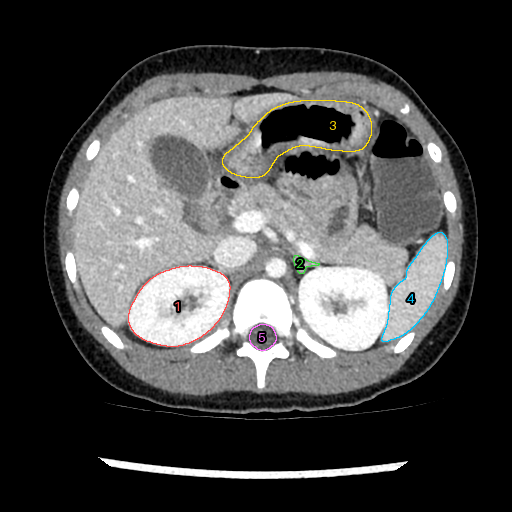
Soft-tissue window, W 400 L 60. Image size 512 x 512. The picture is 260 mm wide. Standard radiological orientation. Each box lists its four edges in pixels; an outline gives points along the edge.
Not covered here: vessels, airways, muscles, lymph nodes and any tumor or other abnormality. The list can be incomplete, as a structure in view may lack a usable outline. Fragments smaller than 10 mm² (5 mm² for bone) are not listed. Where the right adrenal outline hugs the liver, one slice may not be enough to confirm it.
Transverse CT slice, female aged 10, IV contrast given.
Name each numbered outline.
1: right kidney
2: left adrenal gland
3: stomach
4: spleen
5: spinal canal
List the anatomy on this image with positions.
- Spinal canal: outline (259, 324) (266, 324) (271, 326) (276, 335) (276, 340) (273, 345) (265, 350) (257, 349) (250, 343) (249, 340) (249, 334) (251, 329)
- Liver: outline (278, 93) (291, 94) (295, 98) (269, 108) (247, 125) (239, 136) (217, 149) (203, 147) (172, 131) (159, 131) (150, 138) (146, 151) (150, 169) (158, 181) (181, 201) (184, 222) (198, 234) (220, 235) (221, 238) (206, 259) (171, 265) (149, 275) (135, 290) (123, 323) (119, 326) (108, 323) (86, 293) (74, 247) (74, 220) (80, 195) (103, 147) (135, 115) (160, 100) (242, 98)
- Gallbladder: outline (161, 133) (172, 133) (186, 138) (197, 145) (206, 155) (211, 167) (212, 179) (209, 191) (201, 201) (191, 202) (179, 197) (169, 190) (156, 175) (150, 162) (149, 145) (152, 138)
- Spleen: outline (437, 232) (442, 232) (447, 239) (447, 258) (433, 301) (410, 330) (394, 339) (382, 341) (392, 290) (405, 278) (408, 266) (422, 246)
- Stomach: outline (300, 100) (358, 104) (371, 121) (368, 142) (355, 151) (296, 146) (279, 155) (269, 170) (259, 177) (236, 175) (223, 166) (224, 154) (243, 139) (267, 112)
- Pancreas: outline (257, 183) (270, 185) (295, 205) (329, 249) (342, 248) (363, 225) (369, 226) (386, 244) (406, 251) (403, 274) (389, 286) (374, 269) (349, 262) (324, 261) (296, 231) (288, 228) (284, 233) (273, 227) (264, 211) (249, 208) (235, 217) (225, 212) (226, 203) (230, 199)
- Duodenum: outline (219, 174) (227, 174) (240, 180) (242, 182) (242, 187) (223, 204) (220, 210) (220, 221) (217, 229) (215, 231) (206, 231) (200, 225) (199, 210) (202, 204) (212, 192) (216, 177)
- Small intestine: outline (296, 148) (335, 154) (344, 160) (351, 171) (357, 191) (358, 216) (354, 230) (340, 247) (327, 246) (303, 210) (276, 186) (276, 178) (285, 156)
- Large intestine: outline (382, 117) (399, 120) (417, 137) (431, 166) (441, 199) (439, 223) (407, 245) (388, 243) (378, 227) (370, 150) (375, 125)
- Right adrenal gland: left=208, top=260, right=232, bottom=274
- Left adrenal gland: left=293, top=255, right=319, bottom=273
- Right kidney: outline (188, 265) (207, 267) (227, 278) (229, 297) (219, 320) (201, 337) (178, 346) (152, 343) (136, 335) (129, 325) (128, 313) (139, 290) (156, 274)
- Left kidney: outline (329, 266) (364, 268) (379, 275) (384, 282) (386, 320) (374, 343) (365, 349) (349, 351) (335, 347) (318, 336) (302, 316) (297, 296) (300, 280) (311, 270)
- Skeleton: left=65, top=252, right=76, bottom=282; left=66, top=188, right=78, bottom=211; left=86, top=140, right=99, bottom=159; left=101, top=326, right=124, bottom=348; outline (224, 328) (227, 329) (229, 334) (211, 349) (199, 353) (191, 351) (191, 348) (194, 345) (210, 336) (218, 329); outline (257, 280) (273, 282) (282, 288) (287, 296) (292, 314) (289, 335) (279, 334) (275, 327) (264, 322) (252, 325) (245, 334) (234, 332) (236, 326) (233, 320) (233, 313) (238, 295) (248, 282); outline (244, 342) (249, 343) (255, 349) (260, 351) (268, 350) (274, 345) (281, 343) (288, 352) (286, 358) (275, 357) (269, 362) (265, 372) (264, 385) (261, 388) (257, 385) (256, 368) (253, 360) (248, 356) (239, 356) (237, 354) (237, 351) (243, 345); outline (299, 328) (303, 329) (312, 339) (333, 350) (335, 352) (335, 355) (333, 357) (323, 358) (305, 346) (296, 337); left=393, top=332, right=414, bottom=352; left=401, top=105, right=409, bottom=113; left=427, top=143, right=441, bottom=162; left=443, top=191, right=456, bottom=212; left=443, top=262, right=454, bottom=289
- Outer skin contour: outline (205, 44) (316, 47) (365, 56) (387, 66) (405, 80) (456, 143) (467, 165) (475, 195) (475, 277) (467, 313) (457, 335) (435, 364) (419, 377) (351, 407) (288, 413) (209, 413) (156, 405) (121, 392) (100, 377) (74, 345) (54, 303) (44, 258) (44, 212) (56, 164) (75, 132) (125, 72) (159, 52)